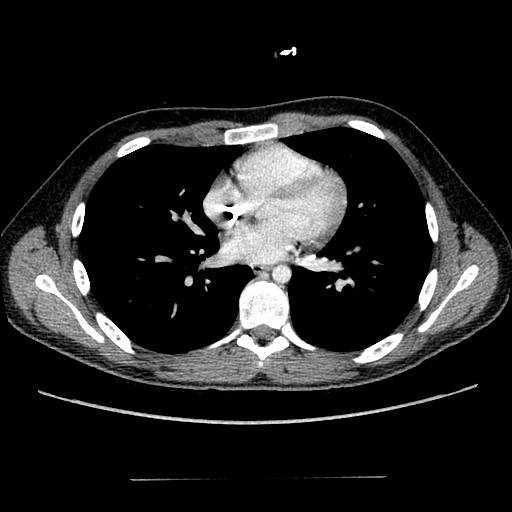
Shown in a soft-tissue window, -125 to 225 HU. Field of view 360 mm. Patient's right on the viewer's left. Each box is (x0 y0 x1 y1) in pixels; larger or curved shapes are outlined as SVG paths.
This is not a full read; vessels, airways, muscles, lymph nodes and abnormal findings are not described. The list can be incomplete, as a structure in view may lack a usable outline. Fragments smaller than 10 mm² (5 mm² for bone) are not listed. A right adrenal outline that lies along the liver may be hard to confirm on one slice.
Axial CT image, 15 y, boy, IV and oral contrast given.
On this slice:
- Spinal canal: (251 324 275 341)
- Right lung: outline M147 146H238L240 149L220 169L201 200L203 213L217 230V250L210 255L202 247L189 252L201 257L196 265L197 272L247 266L252 277L239 292L237 313L225 333L210 343L178 353L145 347L113 321L92 290L80 251L86 205L94 187L117 160Z with a hole M183 187L186 191L179 197L177 194Z with a hole M184 207L192 212V218L205 231V236H196L181 221L171 219L169 208L180 213Z with a hole M157 253L168 255L174 261L154 264L153 256Z with a hole M187 273L194 276V283L188 288L183 284Z with a hole M205 277L212 281L206 293L203 289Z with a hole M174 301L178 302V311L171 318Z
- Left lung: outline M330 128L364 132L382 140L395 151L421 194L430 242L429 265L417 298L384 337L360 349H329L310 343L300 336L290 313L288 287L295 268L336 275L325 286L327 290L332 287L341 292L346 286L353 291L356 289L355 281L347 273L343 274L345 266L342 261L321 254L346 215V182L328 163L310 157L285 142L291 136Z with a hole M356 244L361 245L362 250L346 256L345 252Z with a hole M371 259L385 264L375 266L369 262Z
- Heart: outline M271 140L331 167L345 184V209L332 235L312 253L277 263L238 259L223 245L218 227L203 208V201L218 175L245 149Z
- Esophagus: (252 265 265 273)
- Bones: outline M41 274H45L51 278L61 295L76 308L85 321L103 338L102 341L94 339L85 331L80 325L71 308L61 298L54 293L44 291L36 285L35 279Z; (71 204 84 235); (73 260 89 294); outline M98 314H101L111 321L125 335L128 339L129 347L132 351L131 353L125 351L113 342L103 331L97 321Z; outline M140 137H145L149 141L145 145L130 151L124 155H118V151L123 145Z; outline M236 330H239V333L236 334L233 338L226 342H221L218 345H214L229 336Z; (224 124 277 143); outline M244 334L249 336L252 339L253 343L259 347L268 346L279 336L284 337L288 345L281 350L272 352L261 360L250 349L241 346L237 343L238 339Z; outline M257 281L275 284L283 292L288 306L285 323L289 324L295 335L301 341L310 345L312 347L311 349L301 347L294 343L284 334L282 326L276 328L260 323L248 328L242 325L240 319L241 295L249 285Z; outline M354 120L366 122L375 126L383 134V137H378L361 129L353 127L349 123Z; outline M396 334H399L401 336V339L390 351L380 358L366 362H358L355 360V358L359 357L369 347L389 336Z; outline M473 265L476 266L478 270L477 274L471 282L466 287L457 291L450 297L444 304L433 322L425 330L420 331V326L426 322L431 314L440 306L456 286L462 274L470 266Z; outline M433 270H435L437 274L436 284L430 300L427 305L422 309L419 301L420 292L427 276Z; (426 204 438 240)
- Skin surface: outline M316 96L362 98L387 106L409 119L435 145L510 238V295L489 324L467 340L398 377L365 387L317 393L176 391L138 385L85 367L14 327L1 296V230L89 134L112 120L153 108H246Z